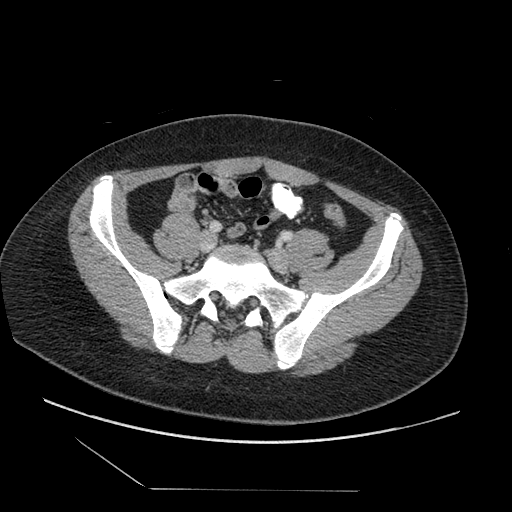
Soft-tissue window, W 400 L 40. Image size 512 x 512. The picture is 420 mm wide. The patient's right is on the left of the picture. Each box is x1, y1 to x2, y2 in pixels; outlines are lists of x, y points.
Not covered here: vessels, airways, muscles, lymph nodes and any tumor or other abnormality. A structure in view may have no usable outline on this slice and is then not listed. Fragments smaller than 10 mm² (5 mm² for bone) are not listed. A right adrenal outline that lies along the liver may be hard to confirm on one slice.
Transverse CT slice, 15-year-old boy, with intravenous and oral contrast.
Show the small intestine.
Outline [201, 171, 232, 179, 258, 174, 268, 181, 287, 184, 292, 190, 303, 194, 303, 210, 293, 218, 282, 215, 263, 229, 257, 230, 252, 228, 254, 218, 265, 213, 272, 201, 267, 190, 257, 199, 241, 201, 237, 197, 229, 197, 222, 193, 215, 195, 199, 190, 195, 195, 197, 199, 195, 210, 169, 209, 167, 203, 177, 176]; outline [238, 222, 245, 223, 246, 230, 238, 237, 229, 237, 227, 235, 229, 229].
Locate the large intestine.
Outline [326, 202, 334, 202, 342, 206, 346, 221, 346, 226, 344, 229, 335, 226, 334, 222, 323, 213, 323, 205].
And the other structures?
Skeleton: outline [103, 176, 111, 177, 112, 227, 119, 250, 136, 270, 154, 277, 159, 282, 163, 296, 180, 317, 177, 338, 169, 352, 162, 351, 156, 345, 153, 337, 152, 317, 136, 281, 124, 265, 101, 242, 90, 225, 93, 190]; outline [212, 256, 239, 266, 260, 262, 278, 283, 307, 296, 299, 309, 287, 313, 276, 327, 270, 311, 256, 295, 249, 295, 231, 304, 218, 290, 213, 289, 208, 293, 217, 315, 217, 319, 213, 320, 202, 313, 205, 303, 202, 297, 198, 297, 192, 303, 185, 303, 168, 292, 164, 285, 170, 280, 198, 272]; outline [256, 309, 258, 310, 261, 323, 249, 326, 245, 322, 246, 317, 250, 312]; outline [393, 213, 400, 217, 398, 221, 402, 229, 396, 240, 386, 272, 374, 284, 335, 305, 311, 331, 303, 345, 300, 357, 293, 365, 281, 368, 277, 364, 279, 358, 275, 349, 276, 334, 299, 316, 313, 293, 328, 295, 341, 293, 364, 275, 381, 243, 385, 222]
Outer skin contour: outline [215, 114, 249, 114, 294, 120, 342, 132, 383, 154, 425, 189, 451, 230, 467, 290, 463, 335, 444, 369, 413, 393, 371, 411, 307, 425, 255, 425, 166, 411, 118, 397, 73, 377, 19, 344, 12, 332, 2, 295, 0, 252, 28, 210, 67, 170, 92, 152, 155, 126]